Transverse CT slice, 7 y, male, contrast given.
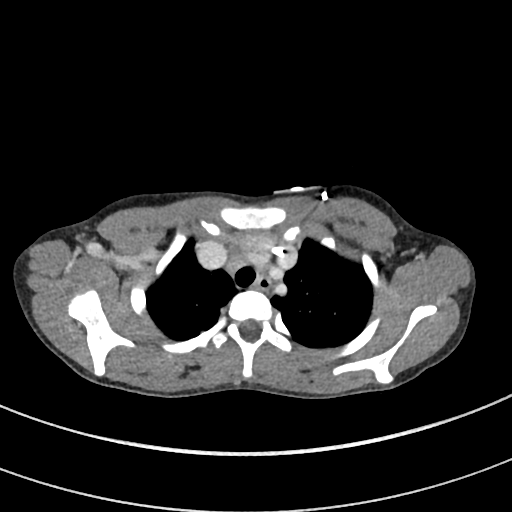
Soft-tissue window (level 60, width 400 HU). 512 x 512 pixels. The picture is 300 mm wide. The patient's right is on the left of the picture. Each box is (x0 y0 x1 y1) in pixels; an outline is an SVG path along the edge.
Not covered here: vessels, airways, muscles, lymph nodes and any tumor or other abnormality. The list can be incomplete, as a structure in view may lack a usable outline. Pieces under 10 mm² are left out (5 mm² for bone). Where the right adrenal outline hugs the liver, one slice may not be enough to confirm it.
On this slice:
| Label | Position |
|---|---|
| Vertebral canal | (240 320 260 337) |
| Right lung | outline M187 242L191 243L197 263L210 273L222 270L233 281L235 293L219 308L217 320L210 327L186 339H174L152 318L146 303V294Z |
| Left lung | outline M306 240L360 266L371 285V308L363 327L354 337L337 345L311 347L297 341L283 321L282 312L271 301L275 296L283 298L287 295L284 277L298 262Z |
| Esophagus | (256 274 271 290) |
| Bone | outline M90 290L95 291L98 295L102 311L110 328L116 334L129 340L133 344L132 346L116 345L111 348L105 356L104 372L101 375L96 374L94 371L92 356L87 344L86 327L68 312V306L71 301L77 295L84 294Z; (131 287 145 313); outline M178 234L182 235L185 238L182 246L161 271L157 273L156 267L159 261L170 248Z; outline M222 319H224L225 322L217 332L219 334H222L226 339L219 347H216L213 339L210 338L204 346H198L188 352H171L164 348L166 344L185 342L195 338L203 332H206L211 329Z; (201 221 219 235); (221 208 285 228); outline M251 290L263 294L268 300L271 316L267 321L275 332L277 331L275 317L278 313L280 315L288 334L281 331L278 333L288 341L290 348L286 351L267 339L264 340L253 354L251 374L245 376L243 374L244 364L241 348L228 333V326L233 323L235 324L239 336L245 342L253 344L260 338L264 321L252 317L237 320L231 317L229 310L232 300L238 294Z; (284 227 299 240); (322 238 334 247); outline M424 305H434L436 307V311L431 315L423 317L414 325L391 357L387 368L389 374L392 377L390 381L386 383L378 381L375 372L372 369L368 368L344 371L338 374H334V369L339 366L377 356L393 347L404 335L412 312L418 306Z; outline M376 319L379 320L377 326L368 341L354 352L342 355L341 354L345 348Z; (362 255 378 285) |
| Body surface (skin) | outline M331 184H351L377 194L413 225L455 244L473 267V301L460 341L442 361L398 389L340 399H297L247 389L161 398L103 387L79 375L44 344L30 326L18 301L13 272L22 252L43 234L83 220L121 198L183 191L258 195L291 187Z |